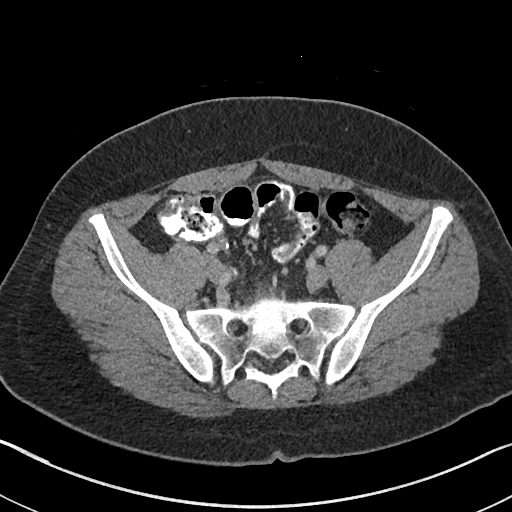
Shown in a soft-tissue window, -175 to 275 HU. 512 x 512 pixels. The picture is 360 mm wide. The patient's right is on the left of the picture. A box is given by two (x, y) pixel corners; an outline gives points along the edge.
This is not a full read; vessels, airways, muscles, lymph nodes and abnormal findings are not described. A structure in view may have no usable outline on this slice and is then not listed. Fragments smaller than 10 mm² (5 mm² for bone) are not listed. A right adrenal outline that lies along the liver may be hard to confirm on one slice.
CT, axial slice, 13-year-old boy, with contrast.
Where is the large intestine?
Outline (201, 193) (211, 193) (217, 199) (217, 210) (228, 237) (229, 256) (225, 254) (216, 241) (202, 244) (177, 242) (169, 238) (160, 227) (157, 216) (167, 199) (178, 194); outline (342, 189) (352, 189) (355, 191) (359, 200) (371, 213) (369, 226) (366, 232) (360, 237) (350, 237) (340, 233) (322, 214) (322, 203) (325, 196) (330, 192).
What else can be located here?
Small intestine: outline (263, 180) (284, 182) (294, 190) (313, 191) (322, 195) (319, 230) (291, 261) (284, 264) (274, 259) (272, 250) (292, 237) (295, 225) (279, 206) (272, 204) (264, 211) (260, 219) (261, 235) (257, 240) (247, 234) (250, 224) (248, 221) (241, 227) (231, 227) (223, 220) (219, 211) (219, 197) (228, 188) (245, 184) (252, 189); (229, 266)-(238, 280)
Bones: outline (95, 214) (103, 216) (129, 272) (137, 283) (153, 298) (176, 310) (184, 326) (209, 356) (211, 359) (211, 378) (208, 381) (198, 379) (186, 369) (172, 349) (156, 313) (115, 273) (96, 229) (90, 221); outline (263, 300) (290, 304) (322, 302) (346, 305) (354, 310) (344, 330) (324, 347) (317, 373) (313, 375) (308, 366) (302, 364) (295, 375) (286, 378) (276, 388) (275, 393) (266, 383) (249, 379) (246, 370) (253, 368) (271, 376) (293, 364) (292, 359) (284, 353) (265, 356) (249, 349) (232, 378) (225, 382) (221, 356) (200, 340) (186, 314) (212, 308) (242, 312) with a hole (234, 317) (245, 321) (250, 318) (252, 329) (241, 337) (232, 335) (225, 327) with a hole (295, 317) (303, 317) (310, 323) (314, 332) (311, 340) (285, 330); outline (437, 207) (446, 209) (451, 215) (451, 220) (442, 232) (429, 263) (419, 276) (374, 318) (361, 351) (351, 367) (340, 378) (328, 383) (326, 376) (334, 347) (349, 329) (364, 305) (389, 293) (406, 276) (422, 245) (432, 219) (432, 213)
Skin surface: outline (232, 96) (317, 98) (368, 108) (409, 126) (469, 175) (486, 197) (511, 244) (509, 396) (435, 433) (383, 451) (221, 467) (152, 457) (98, 441) (28, 407) (1, 385) (1, 278) (16, 258) (42, 204) (58, 180) (89, 150) (122, 130) (173, 108)